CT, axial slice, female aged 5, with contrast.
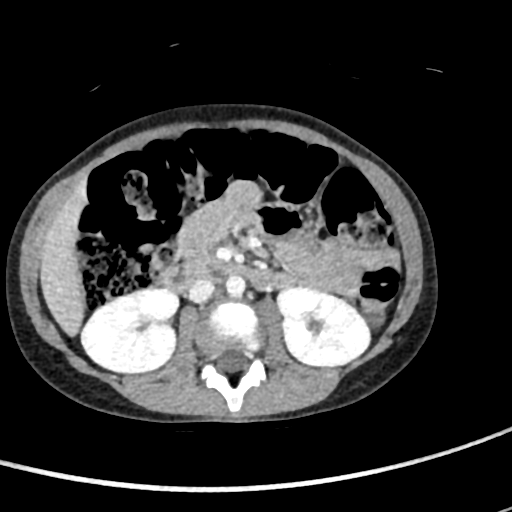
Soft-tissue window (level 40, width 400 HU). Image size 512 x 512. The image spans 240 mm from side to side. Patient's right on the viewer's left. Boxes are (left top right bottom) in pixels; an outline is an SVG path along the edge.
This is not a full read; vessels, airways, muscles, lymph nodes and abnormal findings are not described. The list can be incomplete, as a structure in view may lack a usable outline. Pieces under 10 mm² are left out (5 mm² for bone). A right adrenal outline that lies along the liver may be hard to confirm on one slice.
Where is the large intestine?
Outline M202 126L279 130L332 149L339 155L342 165L355 166L377 190L389 212L399 243L388 248L346 245L327 231L317 203H288L280 200L261 179L239 178L218 199L200 205L188 214L178 235L179 258L167 276L165 287L124 293L102 303L85 317L77 226L86 203L87 174L98 164L133 147L178 130Z; (358 266 402 332).
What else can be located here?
- Liver: outline M81 184L84 186V203L75 226V256L84 307L79 329L74 336H70L55 319L48 306L41 281V258L44 241L52 223L67 199Z
- Right kidney: outline M150 289L169 290L178 298V307L169 318L176 335L171 357L155 369L137 373H118L95 363L84 349L80 335L90 316L117 298Z
- Duodenum: (168 264 191 293); outline M210 258H214L228 263L247 265L259 270H268L272 273V282L266 285L264 290L261 292L257 291L252 285V283L246 277L236 273L228 275L223 282H216L211 278L206 267Z
- Small intestine: outline M238 180L255 183L262 191L264 202L275 201L297 208L302 225L320 241L331 238L355 250H397L401 271L391 264L361 271L355 297L300 284L276 289L273 281L277 272L291 276L295 272L262 241L255 225L243 227L239 221L216 245L214 256L207 260H183L179 240L189 215L218 201Z
- Pancreas: (189 260 208 279)
- Spinal canal: (217 350 245 372)
- Left kidney: outline M291 286L320 290L349 304L369 328L371 339L367 348L354 360L338 366H313L296 359L286 346L282 329L284 316L276 303L277 294Z
- Bones: outline M256 361L260 362L262 365L264 377L257 385L252 386L246 390L239 408L235 411L229 408L226 399L219 391L207 385L202 375L203 370L207 366H211L227 381L232 388H236L248 372L252 364Z; (212 303 256 348)
- Skin surface: outline M214 103L272 105L313 116L386 162L403 178L420 202L429 223L437 269V303L433 322L421 347L407 365L362 399L322 413L282 421H140L92 409L63 395L33 369L21 352L8 316L1 277L14 228L35 192L53 173L87 147L132 120L169 108Z